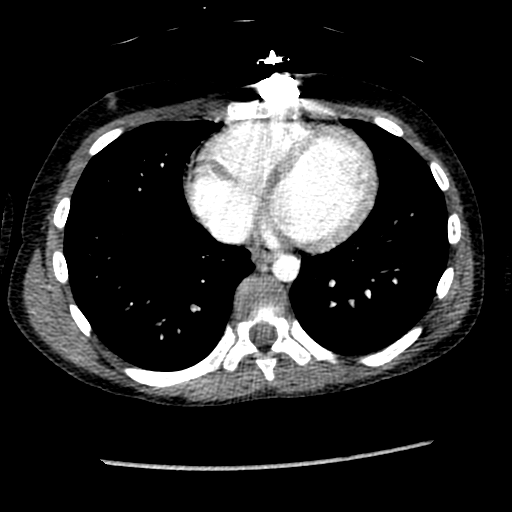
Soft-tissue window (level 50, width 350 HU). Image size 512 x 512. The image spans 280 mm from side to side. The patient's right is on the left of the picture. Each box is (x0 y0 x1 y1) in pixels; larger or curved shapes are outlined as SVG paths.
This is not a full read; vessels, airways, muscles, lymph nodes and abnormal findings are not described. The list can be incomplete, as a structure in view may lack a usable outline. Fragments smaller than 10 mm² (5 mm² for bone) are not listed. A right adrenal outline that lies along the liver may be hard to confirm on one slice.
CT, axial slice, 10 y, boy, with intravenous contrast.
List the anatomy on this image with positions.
| Label | Position |
|---|---|
| Spinal canal | (249 322 276 348) |
| Right lung | outline M204 120L219 126L196 145L184 163L181 173L183 196L192 219L218 243L245 249L252 269L233 290L231 309L223 331L203 358L176 370L149 369L113 351L100 338L76 302L64 254L66 222L74 190L86 166L113 141L153 122Z with a hole M192 301L200 306L199 312L190 311L188 305Z |
| Left lung | outline M356 120L373 124L400 138L424 161L443 196L447 216V258L427 308L403 334L377 349L343 353L325 347L308 334L296 316L290 290L300 273L304 257L324 254L341 245L360 228L374 207L380 173L370 146L349 124Z |
| Heart | outline M264 120L338 125L356 133L368 146L377 179L373 203L356 229L331 249L314 254L293 248L226 242L213 235L192 212L184 180L194 150L226 126Z |
| Esophagus | (252 250 271 263) |
| Skeleton | (53 198 69 227); (53 252 67 281); (70 306 89 333); (91 129 120 153); (127 369 193 386); outline M242 322H245L249 325L248 338L256 348V351L253 353H245L240 355L237 358V362L232 370H228L225 367L224 360H222L214 369H198L199 364L214 350L220 342L228 327L231 329L234 335L233 342L228 350L230 351L233 348L239 340L237 329L239 324Z; (228 102 268 119); (257 359 274 379); outline M266 309L274 310L287 322L288 336L300 347L304 349L306 348L292 334L291 329L295 321L324 352L325 355L317 358L312 354L304 364H300L288 352H277L272 350L271 348L278 338V333L276 326L265 318L263 311Z; outline M415 329L419 330V334L417 337L407 347L390 360L379 365H371L364 361L365 359L371 356L381 353Z; (375 118 402 135); (431 163 448 189); (437 268 453 296); (448 215 460 242) |
| Outer skin contour | outline M278 70L333 74L378 84L414 102L442 131L469 178L481 217L486 279L481 308L471 329L458 344L433 361L370 385L323 395L217 406H166L116 395L88 385L60 369L33 346L15 324L7 304V279L0 269L1 220L23 203L58 136L83 109L121 88L170 79L210 80L243 87Z; (507 254 510 276) |